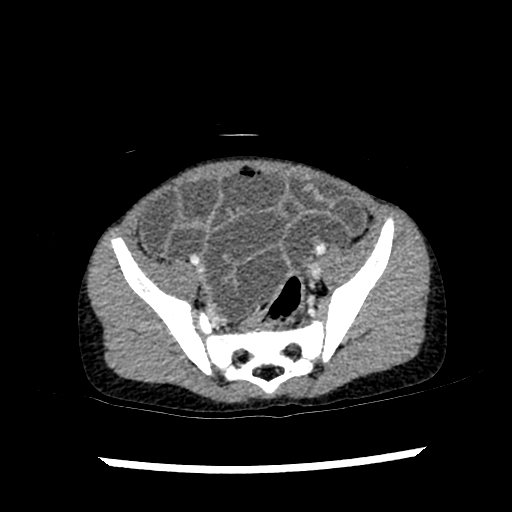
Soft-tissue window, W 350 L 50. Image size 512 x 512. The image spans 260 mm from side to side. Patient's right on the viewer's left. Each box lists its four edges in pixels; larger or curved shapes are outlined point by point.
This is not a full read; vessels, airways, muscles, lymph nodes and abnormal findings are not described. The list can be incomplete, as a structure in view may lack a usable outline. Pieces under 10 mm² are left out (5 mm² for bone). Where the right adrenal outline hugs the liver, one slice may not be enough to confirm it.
CT, axial slice, 5 y, girl, IV contrast given.
Structures:
[{"structure": "small bowel", "location": ["outline (243, 170) (299, 178) (339, 190) (362, 205) (368, 222) (358, 236) (344, 245) (331, 247) (319, 241) (313, 248) (313, 259) (307, 273) (290, 273) (267, 301) (234, 323) (218, 310) (208, 270) (201, 258) (195, 253) (172, 261) (154, 258) (140, 243) (138, 223) (147, 207) (162, 194) (197, 180)"]},
{"structure": "rectum", "location": ["left=240, top=320, right=256, bottom=332"]},
{"structure": "large bowel", "location": ["outline (292, 274) (296, 274) (299, 277) (302, 287) (301, 302) (294, 317) (289, 322) (277, 327) (259, 328) (255, 317) (267, 307) (281, 289) (288, 277)"]},
{"structure": "bone", "location": ["outline (115, 238) (121, 238) (137, 266) (158, 289) (189, 304) (192, 325) (203, 344) (210, 363) (211, 372) (209, 374) (202, 371) (187, 356) (164, 321) (129, 285) (112, 247) (111, 241)", "left=199, top=313, right=212, bottom=333", "outline (388, 219) (393, 222) (394, 229) (388, 262) (327, 361) (323, 360) (320, 352) (309, 360) (309, 371) (292, 376) (267, 392) (246, 379) (229, 379) (226, 370) (211, 360) (206, 345) (210, 336) (293, 331) (315, 321) (321, 322) (324, 336) (332, 294) (365, 264) with a hole (293, 341) (302, 347) (303, 357) (296, 362) (279, 354) with a hole (240, 347) (254, 357) (236, 370) (229, 365) (230, 357) with a hole (269, 362) (281, 365) (284, 373) (268, 382) (251, 374) (255, 366)"]},
{"structure": "body surface (skin)", "location": ["outline (240, 155) (284, 158) (316, 166) (396, 205) (416, 222) (435, 255) (446, 303) (445, 354) (438, 370) (429, 379) (391, 393) (334, 404) (231, 413) (180, 411) (122, 401) (101, 393) (91, 384) (80, 354) (77, 307) (83, 273) (96, 242) (142, 195) (174, 173) (203, 160)"]}]